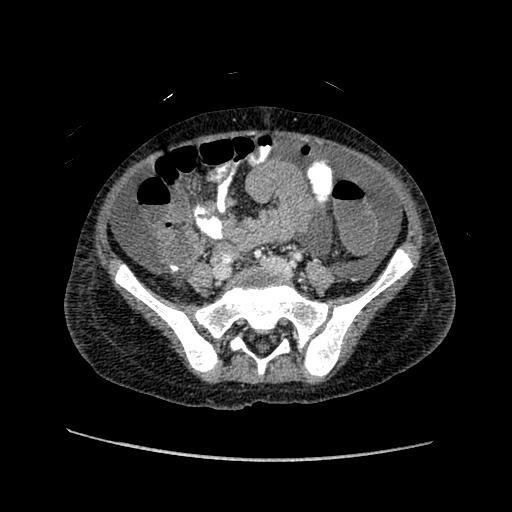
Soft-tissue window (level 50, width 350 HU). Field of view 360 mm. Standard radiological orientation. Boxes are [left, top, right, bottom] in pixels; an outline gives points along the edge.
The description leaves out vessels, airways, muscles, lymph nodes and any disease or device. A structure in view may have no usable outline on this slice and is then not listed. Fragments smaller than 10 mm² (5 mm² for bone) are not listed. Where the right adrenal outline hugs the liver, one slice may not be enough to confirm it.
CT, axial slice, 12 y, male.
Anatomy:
[{"structure": "small intestine", "location": ["outline 236,135 265,135 274,142 277,151 312,160 324,159 332,168 328,196 310,228 292,240 254,247 245,254 229,245 210,245 188,269 174,272 165,266 150,229 144,223 135,189 151,171 154,159 160,153 193,142"], "area": "about 92.7 cm² on this slice"},
{"structure": "large intestine", "location": ["outline 340,178 351,179 365,190 377,219 378,236 375,245 364,255 355,255 349,251 340,235 331,199 333,186"], "area": "about 13.2 cm² on this slice"},
{"structure": "skeleton", "location": ["outline 121,266 125,266 141,286 154,298 164,305 182,312 187,317 196,332 215,352 216,361 210,369 202,371 193,367 181,341 172,327 146,303 117,282 116,274", "outline 277,286 288,286 303,298 327,307 324,320 302,345 295,324 285,317 279,318 269,329 257,329 241,317 234,320 218,337 196,318 199,310 215,303 234,288 261,290", "[231, 338, 245, 349]", "outline 285,340 287,341 289,347 288,350 268,359 264,364 263,371 260,373 258,371 258,362 268,357", "outline 398,250 402,250 407,255 411,262 410,268 375,295 356,314 341,339 338,347 339,354 331,368 323,375 312,374 306,367 306,353 310,342 325,329 335,308 358,299 376,284"]},
{"structure": "outer skin contour", "location": ["outline 249,106 284,108 339,120 381,146 409,173 427,203 453,281 455,309 446,335 422,360 386,381 349,395 313,403 254,403 239,409 190,407 105,379 76,348 64,313 64,297 76,245 94,199 110,175 131,153 169,126 205,112"]}]